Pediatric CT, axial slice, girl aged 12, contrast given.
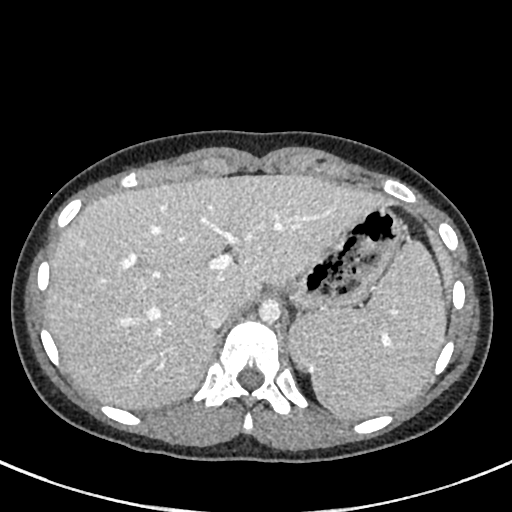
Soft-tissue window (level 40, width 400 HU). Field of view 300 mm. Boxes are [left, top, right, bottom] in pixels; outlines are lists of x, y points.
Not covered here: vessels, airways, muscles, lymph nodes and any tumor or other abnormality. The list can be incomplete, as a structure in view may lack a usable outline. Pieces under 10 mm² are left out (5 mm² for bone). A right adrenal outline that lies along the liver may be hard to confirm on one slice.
Anatomy:
Liver: outline 286,174 306,174 353,186 395,200 415,215 397,204 369,209 288,282 264,286 252,301 225,323 209,366 185,401 151,409 125,408 98,401 70,382 61,369 60,350 43,327 42,320 56,240 86,205 115,192 161,184 242,175; outline 424,222 436,233 451,257 452,302 449,313 447,311 446,295 440,265 432,247; area 168.0 cm²
Vertebral canal: outline 246,369 257,370 261,372 264,376 262,384 250,391 244,388 237,378 239,373
Stomach: outline 380,208 389,208 394,213 402,224 402,231 391,259 367,296 357,305 296,311 286,297 286,286 366,212; area 23.1 cm²
Spleen: outline 411,239 420,242 428,251 442,288 445,325 435,363 421,389 409,401 366,417 349,419 337,415 316,397 310,373 294,364 288,346 290,325 299,315 314,310 363,307 403,244; area 59.2 cm²
Bone: [37, 262, 49, 289]; outline 43,330 48,332 56,347 58,352 57,364 55,364 50,359 44,348 41,338 41,333; outline 74,200 79,200 80,202 80,207 78,211 65,225 60,226 58,223 59,215 63,209; outline 104,406 109,406 126,411 137,418 139,421 136,424 125,424 119,422 109,417 103,412 102,408; [122, 173, 136, 186]; outline 248,321 262,324 275,335 279,367 273,377 273,383 289,405 286,414 277,412 265,398 259,399 252,395 265,380 254,358 251,365 247,362 236,376 236,381 247,392 246,395 229,397 219,405 208,406 204,397 194,399 204,384 211,366 217,363 225,371 220,358 226,339 233,328; [244, 414, 252, 429]; outline 286,369 289,370 295,387 307,403 304,407 300,407 289,399 284,394 277,383 277,378; outline 381,416 389,416 391,420 386,425 377,430 368,433 360,433 356,431 354,428 367,420 378,418; outline 388,180 397,182 406,187 412,193 415,200 406,201 387,192 384,186; outline 449,342 451,342 453,345 450,358 445,367 439,373 436,373 436,362 441,351; outline 444,223 447,224 454,231 457,238 457,245 454,249 450,249 444,243 439,234 439,227 441,224; [453, 281, 464, 308]
Body surface (skin): outline 205,130 309,131 361,142 414,169 457,208 469,225 485,263 491,287 493,325 487,356 477,380 465,399 443,422 427,433 386,451 336,461 192,461 136,451 95,437 62,419 40,398 20,361 10,312 18,257 38,216 66,183 106,156 147,140